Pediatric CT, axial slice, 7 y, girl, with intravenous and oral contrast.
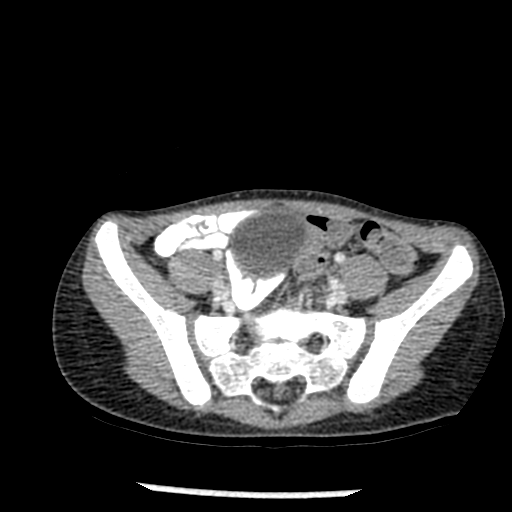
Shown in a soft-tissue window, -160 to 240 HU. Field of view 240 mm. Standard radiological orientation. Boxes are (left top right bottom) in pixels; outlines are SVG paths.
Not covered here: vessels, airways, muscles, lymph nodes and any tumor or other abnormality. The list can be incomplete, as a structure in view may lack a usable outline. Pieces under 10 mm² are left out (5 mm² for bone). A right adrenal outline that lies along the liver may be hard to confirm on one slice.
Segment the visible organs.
- Small bowel: outline M249 209L253 211L232 225L228 231L227 246L234 267L241 275L251 280H265L287 274L276 290L254 309L243 311L236 307L228 287L226 253L223 247L183 248L167 255H160L153 248V240L157 233L185 217Z
- Bladder: outline M269 211H288L301 217L305 222L304 240L295 259L286 270L268 276L249 275L243 272L234 261L230 233L243 220Z
- Large bowel: outline M304 212L375 220L413 246L418 256V264L405 275H395L365 246L350 240L330 253L327 267L320 276L309 281L298 279L294 277L293 272L308 237Z
- Bone: outline M109 221L116 225L119 247L124 259L142 287L165 310L184 317L187 341L210 391L209 398L201 405L186 399L156 330L107 270L95 238L102 225Z; outline M280 309L305 314L328 312L363 319V340L354 354L344 359L347 367L341 379L330 388L306 393L308 383L301 374L281 381L257 375L249 385L260 403H256L249 394H226L210 370L213 358L206 355L196 341L195 321L200 316L231 315L236 318L238 327L227 340V351L245 356L258 344L255 318Z with a hole M305 328L330 339V345L321 354L305 352L294 343L296 333Z; outline M458 245L464 247L471 260V274L409 329L388 366L377 395L366 402H353L348 397L347 390L350 380L369 351L375 335L376 322L402 313L418 300L440 274L453 249Z
- Body surface (skin): outline M249 189L326 192L380 210L454 222L478 239L499 282L503 316L485 367L457 410L422 425L362 437L222 439L181 435L132 423L94 407L74 391L56 360L52 316L64 268L90 226L113 211L160 208Z